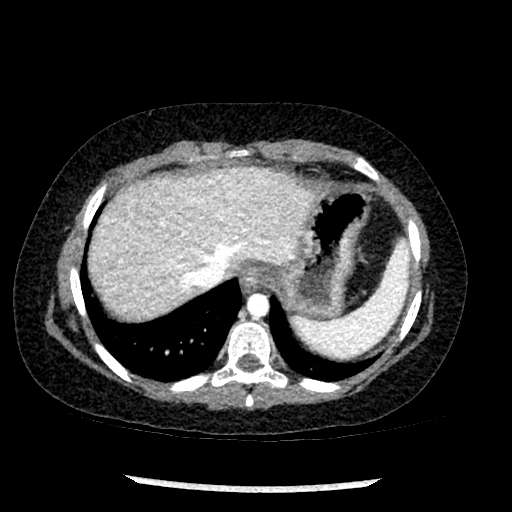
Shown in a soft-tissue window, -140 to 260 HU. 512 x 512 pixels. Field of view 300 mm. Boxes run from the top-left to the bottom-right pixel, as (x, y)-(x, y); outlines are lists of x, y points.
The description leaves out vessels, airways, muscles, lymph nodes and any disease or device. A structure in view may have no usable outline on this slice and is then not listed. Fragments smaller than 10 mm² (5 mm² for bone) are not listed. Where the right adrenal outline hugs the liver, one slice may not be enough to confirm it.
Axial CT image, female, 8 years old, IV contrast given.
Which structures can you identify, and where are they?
| Structure | Location |
|---|---|
| Right lung | outline (231, 280) (237, 283) (241, 304) (213, 360) (200, 371) (172, 372) (163, 378) (138, 373) (112, 354) (90, 318) (84, 294) (86, 287) (95, 308) (104, 318) (116, 324) (136, 326) (165, 318); 26.1 cm² |
| Liver | outline (242, 165) (265, 166) (316, 189) (293, 260) (285, 266) (245, 260) (219, 283) (152, 319) (118, 321) (109, 315) (90, 281) (88, 254) (94, 230) (112, 197) (127, 184) (146, 176); 84.3 cm² |
| Esophagus | (238, 262)-(270, 293); 2.9 cm² |
| Left lung | outline (273, 304) (280, 311) (280, 317) (285, 331) (291, 341) (306, 354) (314, 356) (318, 360) (323, 360) (333, 364) (336, 367) (336, 372) (332, 376) (329, 377) (323, 373) (319, 373) (316, 370) (316, 365) (310, 365) (302, 370) (295, 369) (283, 357) (274, 340) (274, 336) (270, 328) (270, 311); 4.8 cm² |
| Stomach | outline (331, 184) (362, 188) (369, 199) (369, 213) (353, 251) (353, 270) (344, 285) (345, 307) (336, 317) (318, 319) (297, 313) (286, 304) (278, 287) (278, 275) (280, 269) (290, 266) (296, 259) (314, 201) (319, 192); 26.7 cm² |
| Spleen | outline (402, 236) (407, 243) (409, 281) (401, 312) (389, 331) (370, 349) (349, 360) (330, 359) (307, 347) (292, 329) (290, 316) (332, 320) (363, 305) (377, 291); 19.0 cm² |
| Bones | outline (72, 268) (77, 272) (79, 279) (79, 286) (84, 306) (83, 315) (78, 310) (71, 292) (69, 278) (70, 271); outline (103, 186) (105, 188) (101, 200) (91, 220) (85, 228) (83, 225) (83, 218) (87, 205) (96, 192); outline (96, 344) (101, 346) (126, 371) (127, 376) (130, 380) (129, 381) (119, 376) (107, 365) (97, 352); outline (194, 376) (206, 376) (207, 379) (199, 387) (193, 390) (176, 392) (171, 389) (174, 384); outline (245, 322) (259, 325) (267, 334) (269, 341) (268, 363) (274, 372) (286, 378) (286, 383) (283, 387) (272, 386) (268, 381) (246, 383) (230, 380) (218, 386) (212, 384) (211, 381) (214, 374) (221, 370) (228, 362) (228, 346) (233, 329) with a hole (248, 351) (255, 354) (264, 365) (253, 373) (244, 372) (235, 365) (237, 359); (230, 150)-(247, 156); (246, 395)-(253, 405); (301, 378)-(339, 392); (354, 158)-(377, 179); outline (418, 292) (420, 293) (420, 302) (417, 313) (408, 331) (401, 339) (400, 334) (402, 325) (407, 315) (409, 307); (408, 220)-(420, 261) |
| Skin surface | outline (199, 102) (296, 102) (347, 110) (389, 131) (425, 169) (455, 224) (465, 257) (467, 284) (461, 318) (447, 354) (431, 379) (407, 403) (380, 419) (357, 426) (289, 435) (209, 435) (157, 429) (83, 413) (55, 399) (33, 378) (22, 358) (15, 333) (14, 277) (30, 225) (54, 179) (91, 137) (114, 122) (155, 108) |